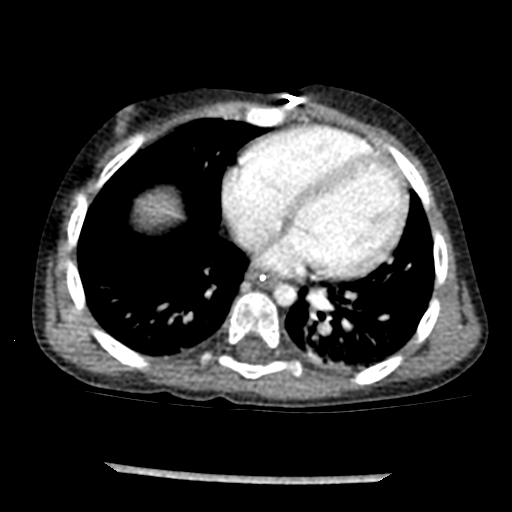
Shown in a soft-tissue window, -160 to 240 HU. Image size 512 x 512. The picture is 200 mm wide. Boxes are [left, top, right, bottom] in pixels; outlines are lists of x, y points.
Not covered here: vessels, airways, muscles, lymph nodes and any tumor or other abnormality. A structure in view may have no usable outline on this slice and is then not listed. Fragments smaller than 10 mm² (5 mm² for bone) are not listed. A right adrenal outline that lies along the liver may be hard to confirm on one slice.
Axial CT, girl aged 2, with intravenous and oral contrast.
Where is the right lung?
Outline 204,118 244,122 262,130 236,151 223,171 219,190 217,234 242,252 247,265 223,321 213,332 172,352 149,354 115,337 93,315 86,301 78,267 78,240 90,206 122,166 138,152 with a hole 157,180 171,181 183,191 192,218 172,236 155,241 128,232 123,218 129,199 with a hole 182,309 194,312 192,323 185,326 177,318 168,325 168,316; 38.3 cm².
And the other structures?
Right nipple region: [111, 103, 138, 137]
Liver: [130, 186, 186, 230]; 3.0 cm²
Heart: outline 297,123 328,124 365,139 393,162 407,187 407,212 399,239 374,269 358,279 300,281 274,275 259,267 239,247 224,225 221,185 231,161 251,141; 36.1 cm²
Spinal canal: [234, 333, 271, 364]
Esophagus: [254, 271, 271, 288]
Left lung: [286, 301, 307, 339]; outline 413,194 419,199 431,238 431,293 415,330 403,344 382,353 363,355 359,349 361,335 374,347 377,341 345,315 339,319 340,330 336,332 334,315 345,310 359,316 364,311 362,306 355,306 360,293 347,285 367,277 382,265 394,263; 11.6 cm²
Bones: [66, 263, 83, 310]; [67, 195, 86, 246]; outline 95,331 108,335 132,351 141,359 144,365 141,367 137,367 121,362 100,343 98,338 94,334; outline 136,136 140,136 142,138 141,143 133,153 100,185 98,185 97,184 102,178 102,173 105,167 116,156 128,148 133,143 131,140; [202, 354, 209, 364]; outline 223,356 226,356 238,363 254,366 259,365 262,367 265,367 275,362 283,362 287,364 298,362 301,368 301,372 299,375 296,375 290,369 284,368 261,374 255,378 246,377 237,370 222,364 220,362 220,358; [229, 293, 278, 347]; [247, 108, 283, 125]; [356, 357, 399, 384]; outline 390,148 393,148 399,152 414,167 419,174 428,193 429,202 427,205 397,164 394,155 389,149; [418, 301, 439, 340]; [434, 234, 447, 283]
Skin surface: outline 308,86 335,86 370,96 390,106 415,127 437,157 459,211 487,318 485,343 474,362 452,381 427,393 389,401 315,409 260,409 222,401 192,401 166,395 112,391 79,381 52,362 41,348 32,323 36,256 56,191 88,139 125,106 164,92 225,88 282,93